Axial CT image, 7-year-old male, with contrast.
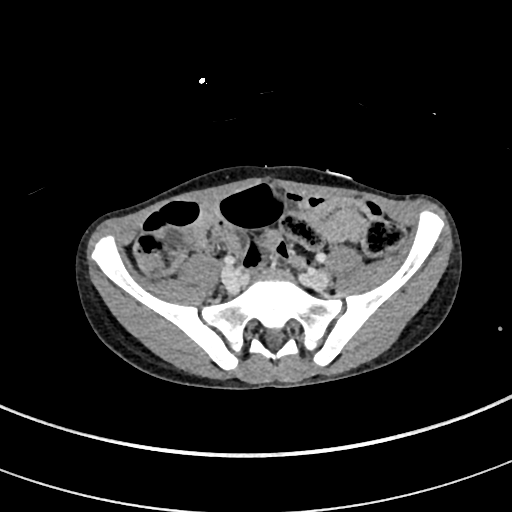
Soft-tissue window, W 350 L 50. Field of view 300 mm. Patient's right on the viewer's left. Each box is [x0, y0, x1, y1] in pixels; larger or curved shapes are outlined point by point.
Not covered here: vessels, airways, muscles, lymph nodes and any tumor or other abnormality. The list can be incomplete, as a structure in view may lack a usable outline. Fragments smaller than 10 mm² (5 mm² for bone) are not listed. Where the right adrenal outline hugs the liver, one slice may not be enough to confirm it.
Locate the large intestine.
Outline 261,182 283,187 286,207 312,221 324,233 326,243 317,251 311,251 283,236 292,254 310,261 305,268 295,267 272,253 252,271 242,267 244,241 236,229 222,218 218,202 228,194; outline 372,218 387,220 403,227 406,230 406,240 397,250 383,256 371,256 364,252 361,245 363,229 365,224; 24.1 cm².
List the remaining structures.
- Small intestine: outline 178,199 199,203 215,202 219,217 240,238 241,251 235,255 221,241 216,247 190,251 173,273 159,277 146,275 133,253 140,226 155,208; outline 288,191 308,195 371,200 380,206 383,216 367,218 363,224 361,235 356,241 347,240 332,243 318,224 288,207; 28.3 cm²
- Bones: outline 109,236 113,239 126,271 143,290 164,302 190,306 197,310 200,320 219,337 227,350 236,358 237,363 233,368 221,367 183,330 134,297 102,270 92,254 97,243; outline 257,282 289,282 315,298 338,300 341,306 312,348 306,346 305,329 297,319 291,317 279,327 269,327 252,317 244,324 241,345 235,349 217,327 204,319 202,311 233,300; [251, 340, 271, 356]; [276, 340, 296, 356]; outline 423,212 436,215 443,224 433,246 419,267 377,307 328,363 324,365 317,363 314,359 316,354 324,346 337,321 347,309 346,299 379,287 403,265 414,243 420,215
- Skin surface: outline 242,165 293,165 328,170 384,192 420,194 438,201 455,224 461,248 457,292 440,325 421,344 387,365 351,377 299,387 214,389 183,385 145,373 114,353 90,325 78,293 76,253 86,230 109,212 144,202 207,172